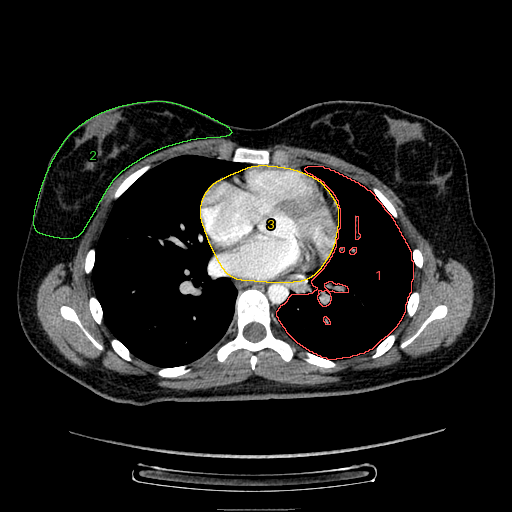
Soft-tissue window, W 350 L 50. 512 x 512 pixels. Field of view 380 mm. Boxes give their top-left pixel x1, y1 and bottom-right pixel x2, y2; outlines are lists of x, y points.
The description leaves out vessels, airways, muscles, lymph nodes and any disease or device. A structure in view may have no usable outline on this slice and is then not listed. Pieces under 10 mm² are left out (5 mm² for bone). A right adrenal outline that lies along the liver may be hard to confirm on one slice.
CT, axial slice, 15-year-old girl, IV and oral contrast given.
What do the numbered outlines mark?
1: left lung
2: right breast
3: heart
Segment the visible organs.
Spinal canal at x1=243 y1=323 x2=264 y2=341. The right lung is at outline [179, 156, 201, 156, 237, 162, 241, 166, 206, 187, 199, 200, 202, 231, 197, 232, 199, 243, 206, 241, 211, 249, 205, 266, 209, 282, 212, 284, 219, 278, 225, 278, 237, 294, 231, 320, 217, 341, 188, 363, 162, 367, 135, 355, 111, 331, 96, 295, 92, 273, 98, 242, 115, 203, 141, 176] with a hole [181, 221, 186, 227, 183, 232, 179, 228] with a hole [170, 234, 180, 238, 189, 249, 182, 250, 170, 242, 161, 246, 157, 239] with a hole [185, 268, 190, 271, 189, 276, 183, 274] with a hole [190, 277, 196, 286, 202, 286, 200, 296, 184, 296, 177, 289, 181, 281]; 112.6 cm². The left lung is at outline [307, 166, 329, 168, 370, 190, 391, 215, 411, 251, 413, 279, 401, 320, 372, 349, 350, 357, 327, 359, 309, 351, 286, 332, 276, 316, 280, 305, 291, 294, 307, 294, 317, 288, 311, 280, 329, 260, 338, 237, 338, 201, 322, 181, 304, 170] with a hole [356, 216, 358, 217, 358, 233, 360, 235, 357, 239, 355, 238] with a hole [329, 281, 346, 286, 348, 291, 329, 291, 324, 286] with a hole [319, 290, 330, 294, 330, 302, 325, 306, 317, 298]; 79.2 cm². Heart: outline [258, 165, 290, 168, 312, 176, 324, 185, 337, 204, 335, 243, 321, 268, 307, 279, 293, 282, 236, 279, 224, 271, 208, 242, 200, 218, 205, 192, 216, 181]; 73.0 cm². Esophagus at x1=253 y1=283 x2=267 y2=292. Right breast at outline [146, 101, 180, 104, 217, 120, 232, 132, 226, 136, 197, 138, 169, 145, 127, 167, 112, 181, 78, 236, 59, 238, 37, 232, 33, 215, 38, 194, 48, 167, 67, 136, 101, 112]; 64.7 cm². Left breast: outline [338, 101, 391, 106, 429, 120, 447, 132, 463, 156, 471, 211, 479, 235, 462, 243, 436, 243, 422, 232, 402, 201, 379, 178, 343, 159, 291, 147, 282, 140, 279, 129, 286, 118, 315, 104]; 79.1 cm². Bones: outline [63, 306, 67, 306, 75, 312, 85, 330, 101, 346, 101, 349, 94, 345, 74, 321, 66, 319, 62, 316, 60, 309]; x1=85 y1=251 x2=94 y2=272; x1=89 y1=298 x2=102 y2=323; outline [115, 340, 121, 343, 127, 349, 129, 357, 128, 360, 119, 355, 113, 348, 112, 343]; outline [145, 167, 147, 169, 126, 189, 116, 196, 115, 193, 121, 184, 132, 174]; x1=160 y1=366 x2=186 y2=377; outline [247, 290, 259, 292, 268, 303, 269, 328, 271, 334, 275, 339, 280, 340, 289, 346, 292, 355, 288, 361, 283, 359, 270, 347, 255, 351, 242, 347, 230, 352, 223, 361, 218, 359, 219, 350, 237, 337, 237, 302, 239, 297] with a hole [254, 319, 263, 324, 266, 329, 266, 336, 257, 343, 246, 340, 241, 334, 243, 327]; x1=234 y1=149 x2=268 y2=163; x1=250 y1=356 x2=257 y2=369; outline [310, 354, 328, 360, 333, 365, 331, 367, 326, 368, 317, 366, 315, 364, 311, 364, 308, 361, 310, 358]; outline [389, 336, 393, 336, 394, 339, 391, 346, 381, 355, 374, 357, 373, 356, 376, 353, 378, 346]; outline [374, 190, 379, 191, 389, 201, 396, 212, 395, 215, 393, 215, 388, 210]; outline [439, 305, 444, 305, 446, 307, 446, 314, 442, 318, 430, 321, 408, 344, 402, 347, 402, 344, 404, 342, 413, 337, 418, 332, 423, 323]; x1=408 y1=293 x2=419 y2=315; x1=413 y1=250 x2=423 y2=266. Skin surface: outline [151, 100, 181, 104, 240, 128, 263, 128, 308, 106, 334, 100, 393, 106, 441, 127, 454, 139, 463, 155, 471, 209, 493, 263, 493, 306, 478, 339, 453, 365, 430, 377, 371, 391, 322, 397, 159, 401, 145, 405, 117, 403, 104, 399, 53, 367, 29, 342, 18, 313, 20, 263, 48, 163, 64, 139, 85, 121, 117, 106].